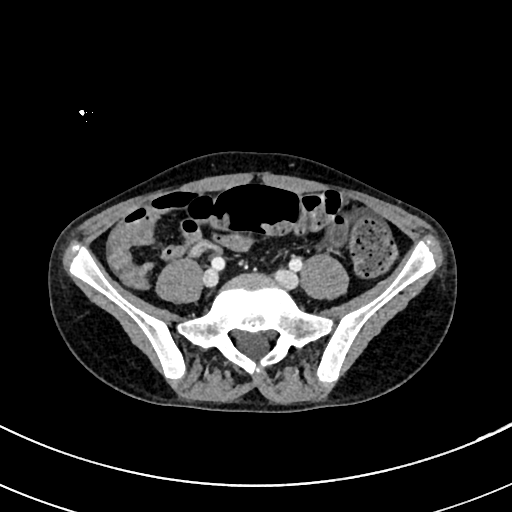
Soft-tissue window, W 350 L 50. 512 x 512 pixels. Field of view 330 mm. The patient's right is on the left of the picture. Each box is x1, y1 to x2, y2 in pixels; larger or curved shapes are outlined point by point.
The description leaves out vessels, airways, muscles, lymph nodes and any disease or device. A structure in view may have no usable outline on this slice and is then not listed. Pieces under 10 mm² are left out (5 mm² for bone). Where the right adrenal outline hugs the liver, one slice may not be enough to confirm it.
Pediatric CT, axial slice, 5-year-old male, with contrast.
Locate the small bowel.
Outline [174, 190, 193, 191, 198, 195, 184, 207, 170, 210, 158, 218, 154, 223, 155, 241, 153, 244, 129, 248, 135, 264, 154, 263, 146, 273, 151, 286, 149, 289, 140, 290, 123, 284, 110, 269, 107, 261, 106, 243, 112, 229, 133, 209, 161, 194]; outline [185, 218, 191, 218, 197, 222, 201, 230, 201, 236, 187, 248, 181, 257, 174, 260, 165, 261, 162, 259, 161, 254, 167, 246, 181, 245, 184, 243, 184, 237, 180, 231, 180, 222]; outline [213, 233, 241, 234, 252, 238, 254, 241, 246, 251, 238, 251, 217, 243, 211, 236]; outline [361, 206, 370, 208, 376, 212, 382, 219, 368, 214, 358, 215, 349, 224, 345, 243, 341, 247, 335, 245, 328, 245, 322, 248, 319, 246, 319, 243, 325, 235, 325, 228, 332, 220, 341, 212].
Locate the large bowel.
Outline [245, 182, 276, 185, 299, 194, 318, 194, 331, 188, 340, 192, 342, 204, 321, 229, 303, 235, 294, 232, 281, 236, 227, 232, 188, 214, 188, 206, 195, 198, 203, 195, 211, 197]; outline [201, 239, 207, 240, 219, 246, 222, 249, 222, 253, 215, 254, 211, 250, 208, 250, 197, 257, 190, 256, 187, 252, 196, 242]; outline [363, 216, 376, 218, 383, 222, 389, 228, 398, 251, 398, 256, 390, 267, 381, 275, 370, 279, 362, 279, 356, 274, 349, 248, 351, 225, 356, 219].
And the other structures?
Bone: outline [76, 245, 80, 248, 83, 247, 88, 252, 104, 278, 125, 300, 166, 325, 183, 360, 184, 371, 180, 377, 170, 378, 165, 375, 160, 359, 150, 340, 138, 323, 124, 309, 70, 271, 71, 263, 79, 251, 73, 249]; outline [241, 288, 247, 291, 264, 288, 283, 290, 300, 311, 330, 320, 330, 330, 300, 347, 291, 345, 281, 359, 265, 365, 260, 362, 275, 347, 280, 336, 277, 330, 270, 328, 253, 332, 236, 327, 229, 330, 227, 336, 233, 346, 258, 369, 251, 373, 226, 357, 216, 346, 203, 347, 179, 331, 179, 325, 207, 314, 223, 291]; outline [421, 241, 433, 256, 434, 268, 406, 285, 379, 307, 362, 324, 355, 335, 345, 354, 337, 377, 332, 381, 321, 380, 317, 373, 318, 368, 326, 347, 341, 319, 381, 295, 399, 275]
Body surface (skin): outline [226, 151, 285, 153, 325, 164, 414, 206, 443, 229, 455, 257, 455, 306, 441, 344, 411, 378, 383, 395, 348, 405, 284, 413, 214, 411, 160, 405, 128, 396, 95, 377, 71, 353, 54, 322, 48, 293, 50, 256, 62, 231, 88, 210, 172, 166, 202, 155]